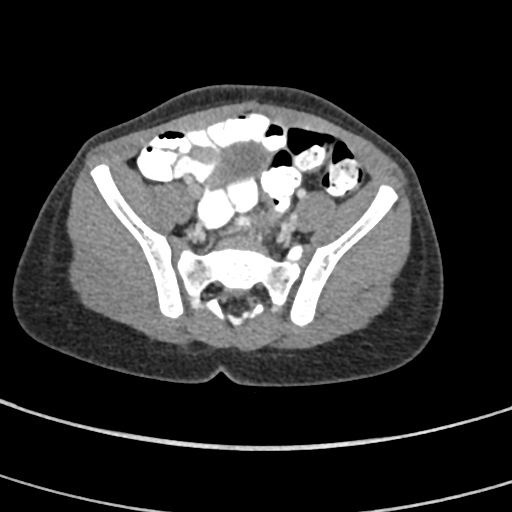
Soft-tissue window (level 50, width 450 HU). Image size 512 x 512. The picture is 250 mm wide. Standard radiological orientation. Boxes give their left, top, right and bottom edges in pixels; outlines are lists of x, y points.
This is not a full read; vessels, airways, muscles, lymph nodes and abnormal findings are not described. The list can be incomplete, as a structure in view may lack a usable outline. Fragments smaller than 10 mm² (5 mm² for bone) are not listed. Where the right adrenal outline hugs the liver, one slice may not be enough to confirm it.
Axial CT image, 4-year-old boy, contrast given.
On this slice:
[{"structure": "small intestine", "location": ["outline (248, 112) (263, 114) (281, 124) (284, 142) (272, 151) (268, 151) (260, 141) (249, 138) (237, 139) (224, 146) (208, 181) (215, 187) (222, 187) (253, 178) (258, 201) (250, 210) (235, 213) (219, 227) (207, 228) (200, 222) (196, 207) (205, 188) (192, 175) (186, 173) (172, 180) (157, 181) (146, 176) (137, 166) (139, 153) (158, 132) (168, 129) (199, 131)"]},
{"structure": "urinary bladder", "location": ["left=210, top=140, right=266, bottom=185"]},
{"structure": "large intestine", "location": ["outline (287, 126) (340, 136) (361, 163) (364, 181) (354, 192) (336, 198) (319, 185) (319, 168) (311, 167) (301, 174) (285, 213) (261, 234) (241, 239) (234, 230) (232, 220) (260, 209) (260, 188) (256, 176) (265, 169) (269, 156) (285, 146)"]},
{"structure": "bones", "location": ["outline (101, 164) (108, 167) (118, 191) (132, 211) (150, 229) (162, 235) (170, 248) (170, 262) (182, 305) (182, 312) (175, 318) (167, 316) (161, 311) (153, 274) (142, 247) (107, 204) (90, 173)", "outline (295, 246) (302, 249) (300, 257) (295, 261) (299, 274) (280, 305) (272, 301) (268, 288) (261, 281) (248, 288) (229, 288) (216, 279) (201, 289) (198, 295) (199, 304) (195, 307) (192, 303) (193, 297) (188, 293) (178, 269) (178, 261) (184, 250) (198, 256) (228, 248) (249, 250) (281, 263) (288, 260) (287, 256)", "left=206, top=299, right=223, bottom=318", "left=250, top=304, right=262, bottom=317", "outline (382, 185) (389, 186) (397, 198) (381, 219) (345, 251) (336, 262) (318, 296) (312, 319) (301, 326) (294, 323) (290, 316) (292, 306) (306, 268) (316, 250) (343, 235) (366, 212)"]},
{"structure": "skin surface", "location": ["outline (217, 84) (284, 86) (310, 92) (355, 117) (408, 160) (431, 215) (443, 266) (443, 303) (439, 321) (426, 346) (409, 362) (374, 377) (328, 385) (253, 387) (222, 378) (199, 383) (170, 383) (124, 375) (83, 363) (44, 346) (21, 326) (12, 301) (16, 267) (44, 200) (79, 149) (96, 134) (166, 100) (195, 88)"]}]